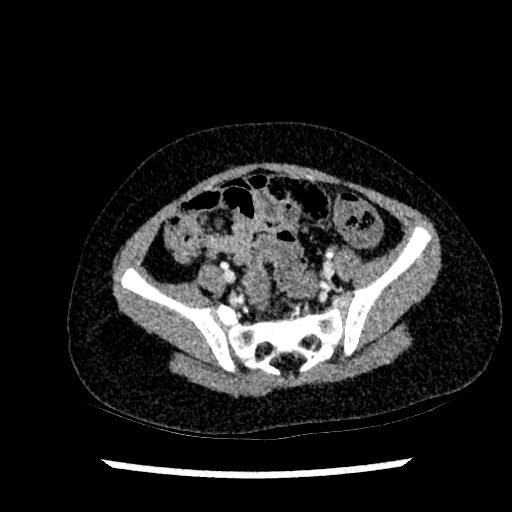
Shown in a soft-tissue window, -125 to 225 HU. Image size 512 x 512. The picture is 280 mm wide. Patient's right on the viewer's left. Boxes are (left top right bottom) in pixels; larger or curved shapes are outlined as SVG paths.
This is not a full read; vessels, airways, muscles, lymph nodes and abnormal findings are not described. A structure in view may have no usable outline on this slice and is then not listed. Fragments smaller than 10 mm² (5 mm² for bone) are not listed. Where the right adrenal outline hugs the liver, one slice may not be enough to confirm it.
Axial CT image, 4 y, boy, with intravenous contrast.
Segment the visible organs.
Large bowel: (163 213 205 265); outline M276 217L295 223L297 239L306 261L317 273L318 290L311 300L287 296L275 281L274 264L266 262L265 269L271 277V303L269 311H264L249 303L242 286V277L246 269V252L252 242L257 221L261 218Z; (333 191 384 250)
Small bowel: outline M257 172L301 175L317 182L330 196V225L326 227L280 216L259 217L242 265L234 261L232 253L220 252L217 257L208 258L206 234L230 235L233 232L231 214L225 208L214 209V214L225 218V224L219 229L209 230L190 214L176 211V206L226 179Z
Bone: outline M130 268L163 295L189 308H209L210 315L225 335L229 356L234 366L233 369L227 370L219 363L204 335L190 319L166 305L125 288L121 280L126 270Z; outline M417 227L429 234V240L420 254L375 298L351 353L347 354L344 350L343 331L337 342L331 345V354L304 371L301 367L308 359L301 351L279 350L267 340L255 345L253 360L259 363L270 357L268 364L278 374L251 367L246 364L248 357L243 358L236 353L228 335L232 325L225 324L217 313L221 305L234 312L241 326L292 321L308 315L325 314L335 308L340 313L343 328L355 291L371 285L392 266Z with a hole M310 333L316 334L323 342L318 352L297 346V342Z
Body surface (skin): outline M264 121L311 123L354 136L383 151L419 177L458 216L485 256L501 302V322L495 344L484 368L471 383L449 395L364 419L220 436L169 431L138 423L102 404L87 390L70 356L67 320L78 261L96 218L130 173L164 145L214 126Z